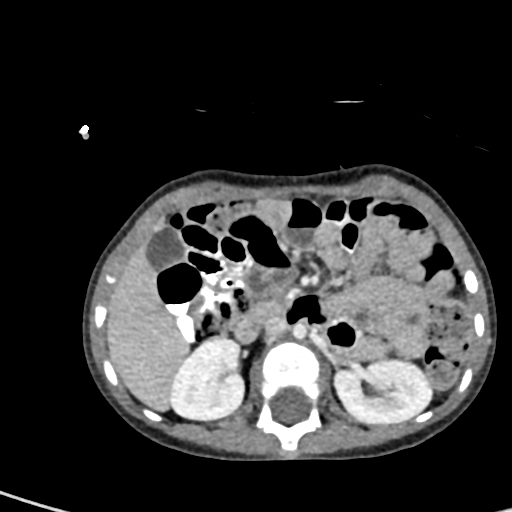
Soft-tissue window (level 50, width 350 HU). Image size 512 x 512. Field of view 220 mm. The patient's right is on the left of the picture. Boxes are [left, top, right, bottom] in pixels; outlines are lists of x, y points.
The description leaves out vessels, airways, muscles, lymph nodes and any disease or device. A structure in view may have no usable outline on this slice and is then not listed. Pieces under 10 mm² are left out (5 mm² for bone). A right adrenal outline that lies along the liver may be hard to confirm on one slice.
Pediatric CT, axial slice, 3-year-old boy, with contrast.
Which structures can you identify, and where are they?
- Spinal canal: outline 287,390 296,390 302,393 306,398 309,406 306,415 293,423 283,423 278,421 274,417 272,409 272,405 275,398 280,393
- Liver: outline 142,246 143,261 153,277 155,296 189,347 171,379 166,411 147,406 130,392 119,377 109,352 107,324 114,294 128,261; [154, 214, 165, 229]
- Gallbladder: outline 161,227 170,227 177,232 180,239 185,245 186,254 182,259 170,263 157,272 154,272 148,265 144,256 144,252 149,237
- Duodenum: outline 259,301 271,301 279,303 282,307 281,314 266,318 258,335 252,341 238,341 234,337 235,327 246,315 255,308
- Small intestine: outline 370,194 419,208 428,218 436,238 449,247 461,274 459,287 433,299 427,306 420,355 415,361 395,357 356,361 338,355 317,328 301,322 288,325 284,320 282,303 260,298 246,279 231,271 219,251 220,239 227,226 251,214 260,199 300,196 322,207 335,197 351,199
- Large intestine: outline 236,199 251,201 252,210 226,224 219,237 218,254 229,271 255,291 257,301 235,323 230,335 193,344 183,337 175,318 164,309 155,290 156,275 184,260 188,253 178,230 168,220 174,213 194,204; outline 441,298 463,302 468,308 471,322 471,346 467,361 456,382 446,391 438,391 433,387 422,360 428,309 435,300
- Right kidney: outline 219,339 231,340 239,346 237,366 244,384 241,402 234,411 218,419 194,420 182,417 171,405 174,377 194,350
- Left kidney: outline 388,359 405,360 416,365 431,385 431,399 423,410 409,419 389,424 363,423 353,417 342,404 334,386 335,373 339,370 359,372 361,389 366,396 386,394 387,387 374,377 367,367 373,362
- Bones: [95, 306, 106, 326]; [104, 362, 117, 384]; [146, 412, 158, 419]; outline 265,404 269,408 271,419 274,422 286,428 290,428 300,422 307,420 312,410 314,409 317,411 320,424 312,431 308,431 301,435 297,440 294,449 284,449 282,447 281,441 274,433 265,432 261,427 257,425; outline 284,343 294,343 303,346 313,354 317,361 318,371 314,383 318,393 314,399 301,386 295,384 278,387 268,398 263,394 263,387 266,381 263,372 264,361 273,348; [418, 414, 429, 420]; [460, 370, 471, 390]; [464, 271, 477, 292]; [474, 314, 483, 335]
- Skin surface: outline 369,163 401,168 430,185 460,220 484,262 495,300 496,342 487,376 468,407 442,431 413,447 378,457 346,460 209,459 163,446 126,422 103,396 91,375 84,352 82,320 93,269 107,244 134,210 164,184 197,170 221,168 266,174 307,174